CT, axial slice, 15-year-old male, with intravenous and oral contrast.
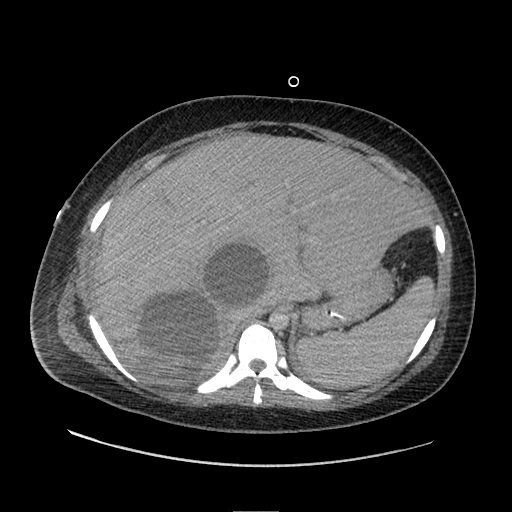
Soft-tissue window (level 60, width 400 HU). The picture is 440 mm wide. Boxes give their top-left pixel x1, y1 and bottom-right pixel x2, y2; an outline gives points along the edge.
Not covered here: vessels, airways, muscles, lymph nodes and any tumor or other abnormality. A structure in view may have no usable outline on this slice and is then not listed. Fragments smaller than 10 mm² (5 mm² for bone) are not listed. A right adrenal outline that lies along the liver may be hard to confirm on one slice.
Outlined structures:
| Structure | Location |
|---|---|
| Vertebral canal | x1=249 y1=358 x2=265 y2=371 |
| Liver | outline [236, 136, 304, 139, 356, 154, 403, 188, 424, 213, 429, 225, 412, 229, 395, 239, 383, 252, 370, 280, 358, 289, 343, 293, 327, 292, 316, 299, 284, 301, 244, 317, 237, 325, 218, 369, 207, 378, 185, 387, 152, 385, 136, 377, 124, 365, 98, 315, 93, 291, 93, 266, 102, 226, 114, 206, 149, 175, 198, 146]; area 389.0 cm² |
| Spleen | outline [424, 276, 430, 277, 434, 283, 429, 313, 411, 349, 390, 373, 364, 385, 338, 389, 322, 385, 303, 372, 295, 350, 299, 338, 333, 329, 347, 332, 387, 309, 418, 278]; area 57.5 cm² |
| Stomach | outline [381, 264, 389, 273, 391, 290, 388, 298, 380, 307, 369, 315, 344, 325, 314, 331, 307, 331, 302, 328, 300, 314, 305, 305, 328, 302, 339, 296, 362, 290, 370, 283]; area 20.2 cm² |
| Bone | outline [90, 316, 93, 316, 99, 325, 118, 362, 134, 379, 128, 377, 122, 372, 104, 353, 93, 334, 89, 322]; outline [107, 202, 109, 202, 107, 212, 99, 225, 94, 231, 92, 231, 90, 228, 94, 216, 98, 210]; outline [254, 324, 266, 328, 273, 335, 277, 354, 275, 367, 284, 377, 293, 375, 329, 397, 324, 399, 309, 398, 289, 388, 280, 389, 269, 377, 258, 377, 266, 366, 266, 363, 259, 358, 252, 359, 248, 364, 255, 376, 246, 376, 230, 386, 225, 385, 215, 391, 200, 392, 198, 388, 212, 378, 225, 365, 231, 355, 235, 357, 235, 362, 229, 372, 231, 373, 238, 366, 240, 363, 238, 356, 240, 338, 242, 333]; x1=253 y1=384 x2=261 y2=403; x1=278 y1=358 x2=285 y2=367; outline [431, 320, 434, 320, 434, 326, 427, 341, 418, 353, 408, 361, 421, 333]; x1=435 y1=226 x2=445 y2=252 |
| Body surface (skin) | outline [236, 94, 324, 100, 373, 112, 413, 135, 443, 169, 471, 236, 475, 260, 475, 306, 469, 338, 459, 364, 447, 382, 426, 400, 389, 417, 341, 429, 307, 433, 219, 433, 174, 425, 120, 409, 59, 383, 38, 361, 30, 337, 32, 293, 56, 216, 76, 186, 123, 134, 149, 116, 189, 100] |